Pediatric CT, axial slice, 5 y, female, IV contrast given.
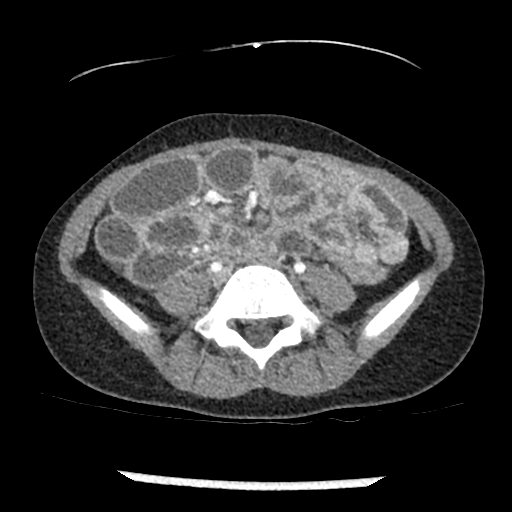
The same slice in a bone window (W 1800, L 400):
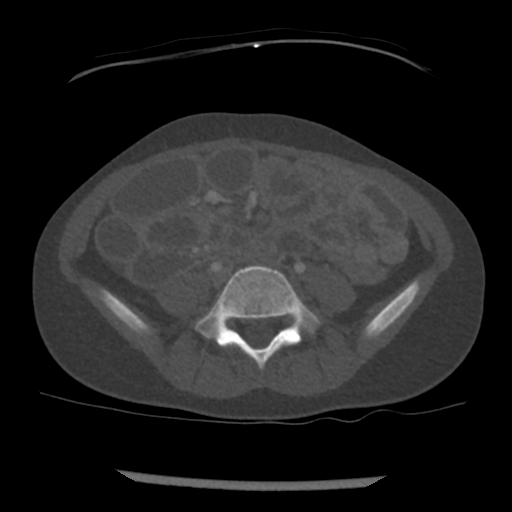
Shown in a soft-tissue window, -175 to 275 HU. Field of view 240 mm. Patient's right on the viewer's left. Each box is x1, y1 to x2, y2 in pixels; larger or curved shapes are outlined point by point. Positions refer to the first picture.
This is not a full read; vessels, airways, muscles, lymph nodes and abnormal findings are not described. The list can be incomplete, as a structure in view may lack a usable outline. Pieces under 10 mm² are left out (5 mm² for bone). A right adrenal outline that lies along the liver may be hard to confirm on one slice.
Outlined structures:
Small intestine at outline [235, 144, 253, 147, 258, 156, 276, 154, 290, 160, 309, 157, 346, 166, 381, 185, 400, 204, 406, 216, 408, 247, 403, 259, 396, 263, 363, 260, 315, 243, 309, 254, 277, 253, 239, 258, 215, 256, 157, 287, 147, 288, 132, 282, 100, 256, 95, 243, 96, 226, 111, 212, 109, 200, 128, 176, 163, 158, 181, 154, 204, 157]. Large intestine at outline [319, 249, 326, 250, 345, 258, 385, 266, 388, 269, 387, 275, 382, 281, 378, 283, 367, 285, 354, 284, 336, 264, 322, 256, 318, 251]. The bones are at outline [101, 290, 107, 291, 128, 307, 147, 325, 148, 331, 143, 331, 139, 333, 121, 320, 100, 298]; outline [251, 265, 266, 266, 282, 273, 301, 302, 319, 321, 313, 332, 302, 328, 301, 340, 296, 344, 283, 345, 267, 359, 261, 369, 239, 347, 221, 346, 195, 328, 196, 323, 214, 305, 228, 280, 240, 268] with a hole [286, 314, 294, 319, 293, 323, 280, 330, 263, 348, 253, 348, 225, 323, 232, 317, 264, 318]; outline [416, 280, 418, 282, 419, 289, 412, 302, 383, 331, 376, 336, 368, 337, 365, 334, 365, 328, 368, 323, 391, 300]. Skin surface: outline [207, 113, 275, 114, 320, 124, 421, 178, 458, 209, 469, 225, 481, 255, 483, 303, 475, 338, 463, 359, 447, 376, 429, 389, 401, 401, 277, 421, 254, 421, 214, 417, 112, 397, 80, 382, 59, 364, 41, 335, 33, 301, 34, 259, 46, 226, 81, 185, 126, 149, 166, 124].